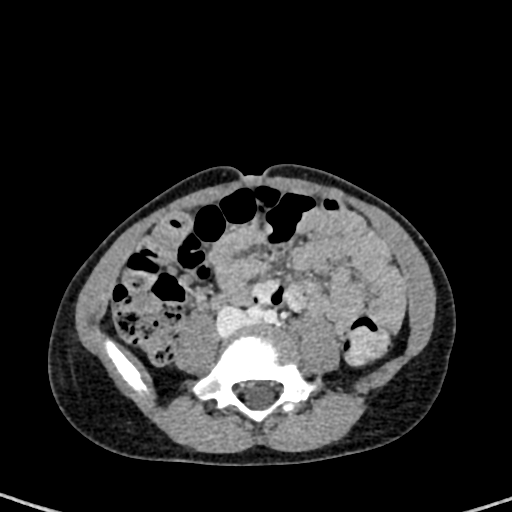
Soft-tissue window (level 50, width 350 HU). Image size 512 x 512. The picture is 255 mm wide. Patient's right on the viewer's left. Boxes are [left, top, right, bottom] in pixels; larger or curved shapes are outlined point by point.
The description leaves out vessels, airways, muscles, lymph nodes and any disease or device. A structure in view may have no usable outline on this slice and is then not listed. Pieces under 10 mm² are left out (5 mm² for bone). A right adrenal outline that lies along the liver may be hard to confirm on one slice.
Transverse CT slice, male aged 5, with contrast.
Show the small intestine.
Outline 259,184 333,198 368,221 387,246 404,286 405,309 395,335 371,314 360,312 349,321 345,337 340,340 331,322 307,314 312,299 303,280 319,284 321,293 329,296 330,277 339,267 349,269 355,284 364,278 347,254 335,259 327,257 327,270 294,268 292,249 310,242 315,236 314,230 299,232 282,245 253,244 234,254 236,259 258,258 272,266 270,276 257,281 249,289 248,297 252,304 247,309 232,304 214,312 189,308 189,294 198,304 222,291 216,279 213,276 208,282 196,281 186,286 165,267 176,263 178,247 192,232 200,209 238,188; [194, 286, 209, 295].
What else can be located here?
- Large intestine: outline 174,210 188,214 192,228 178,244 175,261 162,269 175,276 186,290 187,310 174,359 157,367 143,349 130,346 121,339 112,316 110,296 134,248 160,218; [251, 272, 310, 313]; [342, 314, 392, 367]
- Bones: outline 107,342 111,342 137,370 139,373 139,378 145,386 145,389 138,390 134,388 123,377 108,354 106,347; outline 243,337 259,338 269,344 276,354 274,362 278,366 293,364 302,380 313,386 307,397 291,402 292,408 288,410 284,409 284,406 290,402 284,401 259,421 233,404 219,407 214,397 203,399 194,387 211,373 224,352 with a hole 248,379 277,380 284,386 283,393 269,409 249,410 231,391 231,386 235,382
- Skin surface: outline 283,164 328,172 373,194 405,217 434,252 451,289 455,334 445,377 430,409 405,434 379,447 330,459 284,465 225,466 137,459 105,449 82,435 56,403 47,364 49,340 58,306 75,273 120,223 181,180 214,167 258,174